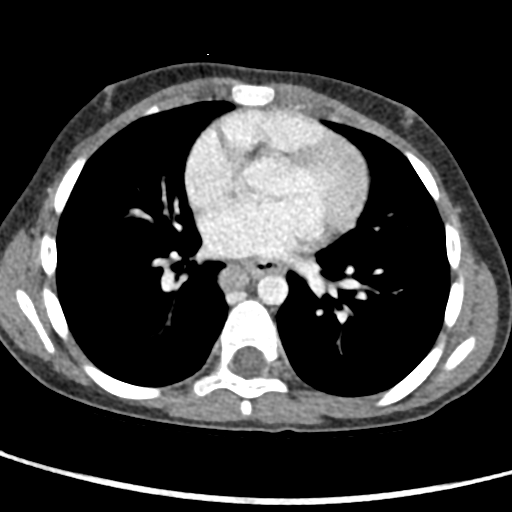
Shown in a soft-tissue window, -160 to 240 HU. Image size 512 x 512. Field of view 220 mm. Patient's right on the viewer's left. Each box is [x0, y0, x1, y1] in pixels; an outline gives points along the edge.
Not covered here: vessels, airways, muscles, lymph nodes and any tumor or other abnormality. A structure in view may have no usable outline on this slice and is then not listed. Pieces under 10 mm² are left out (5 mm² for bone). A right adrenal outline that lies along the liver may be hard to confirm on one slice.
Axial CT image, girl aged 6, with contrast.
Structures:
Right lung: outline 200,102 226,102 231,107 208,118 185,154 185,202 199,236 199,244 187,256 187,261 197,266 208,262 218,264 214,274 215,286 223,296 227,311 207,356 190,375 163,385 130,383 101,369 80,346 68,324 58,292 60,220 84,167 110,139 142,118 with a hole 163,173 167,176 168,200 175,193 180,199 182,215 178,219 184,225 180,234 161,215 159,178 with a hole 133,206 142,207 156,223 152,225 136,218 123,219 121,217 127,209 with a hole 171,249 177,249 184,256 183,261 191,273 178,294 172,325 161,336 151,338 149,336 163,325 171,295 159,289 161,270 150,268 148,264 153,257 166,255; 57.8 cm². The right nipple region is at [103, 85, 113, 112]. Heart: outline 250,108 281,108 301,113 349,142 365,162 367,190 356,217 340,235 313,252 299,256 224,253 214,248 198,227 185,181 192,150 200,136 215,122 233,112; 40.3 cm². The spinal canal is at [232, 348, 265, 377]. Esophagus at [244, 259, 282, 277]. The left lung is at outline 336,127 352,128 374,136 394,148 409,163 427,191 443,227 449,270 443,317 427,352 392,385 361,395 330,393 305,381 294,368 278,329 278,313 290,295 290,273 304,282 319,300 324,297 332,300 325,307 317,306 313,314 319,318 331,307 330,312 339,326 332,345 341,356 344,355 344,326 349,318 356,316 342,300 341,291 352,291 353,299 362,302 370,298 369,292 377,296 382,293 356,278 356,267 352,263 343,267 338,278 331,279 323,273 324,268 318,260 320,252 363,227 360,219 374,186 370,160; 45.5 cm². The left nipple region is at [401, 107, 413, 129]. Bones at outline 18,290 25,293 30,299 35,310 35,313 53,347 53,351 51,352 46,348 34,325 20,307 16,297 16,292; [40, 236, 56, 274]; outline 45,289 47,289 55,296 61,308 67,330 64,337 56,331 47,314 43,295; outline 81,159 84,161 81,169 61,210 57,211 54,206 54,199 57,189 68,170 78,160; outline 86,366 95,368 100,372 127,384 143,388 155,389 158,391 158,394 155,397 143,399 126,398 113,394 98,384 88,374 85,369; outline 249,300 260,304 269,316 277,339 276,356 269,361 254,345 244,345 233,353 226,367 231,373 246,380 276,379 285,386 286,390 265,391 255,397 244,397 226,387 219,387 198,395 194,390 195,384 215,375 221,367 221,336 231,312 240,303; [233, 85, 273, 105]; outline 439,347 441,347 441,353 434,367 415,388 396,401 387,404 379,403 389,391 403,380 435,348; outline 407,153 411,154 418,159 431,174 438,191 438,197 436,199 430,193 420,178 412,165; [445, 281, 463, 326]; [446, 225, 460, 267]; [446, 337, 474, 369]. Skin surface at outline 192,62 298,71 335,78 403,104 430,126 459,165 510,262 510,346 483,379 438,411 408,423 315,433 226,431 149,421 75,401 41,383 1,348 1,215 18,198 62,128 97,93 113,83 149,70.